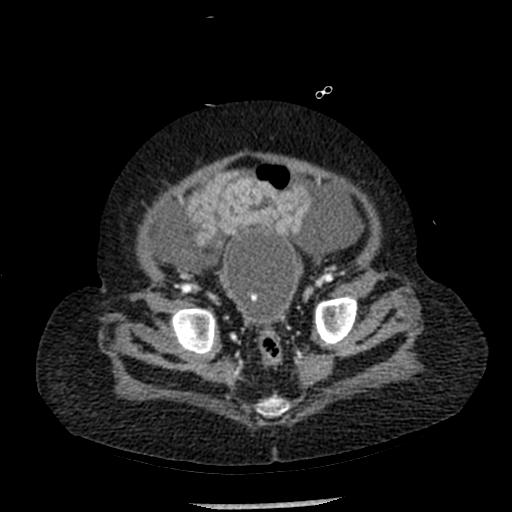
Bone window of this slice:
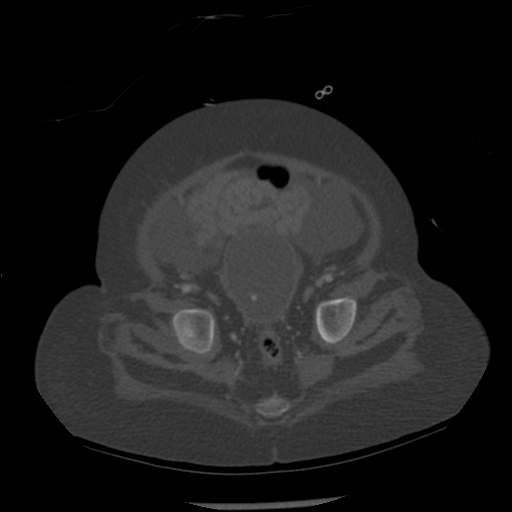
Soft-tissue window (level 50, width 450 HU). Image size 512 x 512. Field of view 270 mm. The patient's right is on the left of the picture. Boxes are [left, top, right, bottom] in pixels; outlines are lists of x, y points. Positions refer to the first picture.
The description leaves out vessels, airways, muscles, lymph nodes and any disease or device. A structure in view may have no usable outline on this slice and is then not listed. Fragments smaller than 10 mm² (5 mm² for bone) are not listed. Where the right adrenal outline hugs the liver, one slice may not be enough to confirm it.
Axial CT image, 2 y, male, contrast-enhanced.
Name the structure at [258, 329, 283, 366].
Rectum.
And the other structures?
- Small intestine: outline 261,162 291,166 297,179 316,196 306,211 301,233 289,237 253,229 236,236 229,235 219,253 211,254 199,249 181,212 191,191 208,177 222,171 253,168
- Large intestine: outline 174,248 180,248 203,258 209,263 209,265 207,268 201,268 196,273 166,262 163,259 164,256
- Urinary bladder: outline 254,231 283,237 291,246 298,263 298,279 291,301 284,313 272,322 248,320 230,297 224,282 224,262 230,241
- Bones: [173, 309, 214, 353]; [254, 397, 289, 415]; [316, 297, 356, 343]
- Skin surface: outline 250,99 279,100 318,110 353,131 384,162 409,204 421,265 466,304 483,329 488,349 483,371 460,408 439,423 385,443 329,457 272,465 218,467 137,455 85,439 71,431 44,399 36,380 35,362 40,337 53,310 67,295 89,284 95,277 100,219 112,185 136,150 171,121 212,104